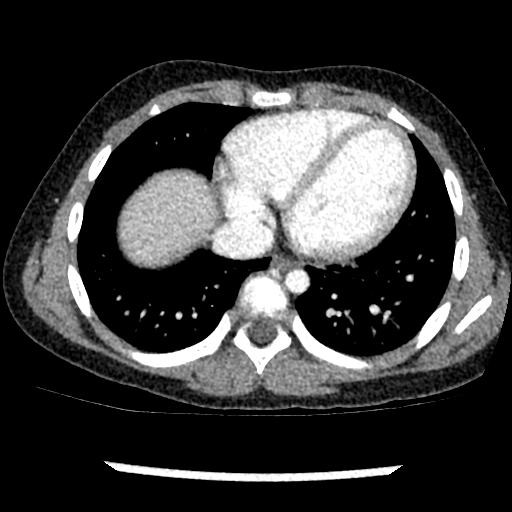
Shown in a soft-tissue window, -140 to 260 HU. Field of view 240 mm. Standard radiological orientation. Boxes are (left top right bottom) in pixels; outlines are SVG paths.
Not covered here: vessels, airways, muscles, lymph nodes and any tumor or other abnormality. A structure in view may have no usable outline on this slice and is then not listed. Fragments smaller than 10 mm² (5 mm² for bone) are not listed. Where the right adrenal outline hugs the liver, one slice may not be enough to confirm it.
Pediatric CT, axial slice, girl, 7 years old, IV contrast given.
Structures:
Right lung at outline M187 102L245 107L251 113L222 138L208 174L186 166L163 168L147 176L127 196L115 222L118 250L129 264L144 270L166 269L201 249L231 260L268 258L269 262L264 269L252 271L244 278L233 304L205 337L184 347L155 351L130 343L100 319L80 274L77 245L88 197L112 152L150 118Z. Liver at outline M174 168L193 170L207 179L223 219L204 246L182 259L156 269L137 267L120 250L116 232L118 215L124 202L150 176Z. The heart is at outline M312 108L371 116L391 122L406 133L415 159V182L399 219L370 249L338 262L298 263L273 252L243 259L213 253L210 249L212 240L226 219L213 185L216 156L225 136L241 122L261 114Z. Spinal canal at (253 322 274 342). Esophagus at (270 255 293 273). Left lung: outline M413 139L419 141L437 167L453 217L451 268L441 296L432 309L424 307L417 316L407 319L396 310L404 302L400 297L387 305L369 301L366 311L358 313L349 297L341 302V292L332 291L329 293L330 303L322 309L323 327L313 333L296 303L314 280L319 276L325 280L331 273L336 276L348 274L352 282L357 271L374 262L371 254L404 217L409 226L412 223L416 209L406 213L418 179V158Z with a hole M413 270L416 280L407 284L403 275Z. Bones at (67 202 82 241); outline M70 265L75 269L79 275L87 295L90 309V314L88 316L83 313L79 308L70 289L67 275L68 267Z; (88 146 110 180); outline M225 314H227L229 318V329L220 341L217 348L210 354L201 356L183 364L166 367H154L143 364L133 358L131 355L132 352L143 354H166L193 346L209 336L218 326Z; (150 105 159 114); outline M278 328L286 333L290 339V342L287 347L278 351L266 363L261 373H258L255 364L248 355L235 344L234 338L238 331L242 329L250 344L255 348L262 349L268 347L277 337L279 333Z; outline M263 276L276 282L286 299L285 307L283 309H277L274 311L272 316L268 315L264 311H258L254 313L252 311L253 308L248 301L245 304L243 303L245 301L243 298L245 294L246 285L252 279Z; (252 92 290 105); outline M296 316L299 318L309 334L319 343L335 352L364 362L368 366H364L361 368H349L339 366L331 362H328L308 351L302 344L293 329L292 323Z; (388 108 413 130); outline M447 302L449 303L450 307L447 317L441 327L429 341L420 347H417L416 346L418 342V336L425 323L438 308Z; outline M447 169L453 173L460 186L463 204L461 214H458L456 212L446 187L444 174Z; outline M462 237H464L468 242L469 259L468 266L464 275L460 279H458L453 273V262L456 245Z; outline M488 295L491 298V302L485 311L458 333L455 330L456 326L476 303Z. Skin surface at outline M172 60H203L261 70L371 66L413 80L443 103L471 138L510 211V303L491 353L472 380L436 395L369 407L265 411L209 409L177 403L102 378L54 355L24 332L1 297V257L26 205L77 125L108 90L141 69Z.